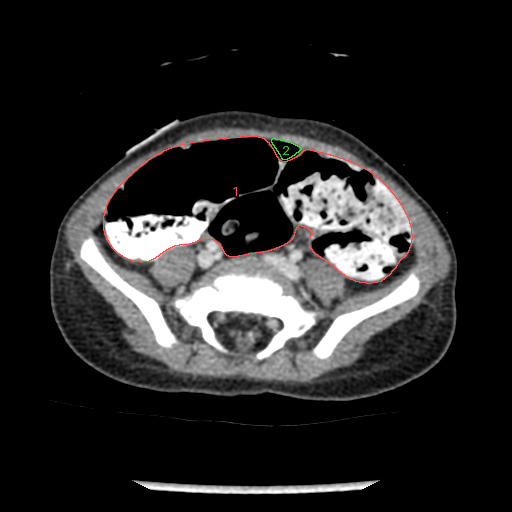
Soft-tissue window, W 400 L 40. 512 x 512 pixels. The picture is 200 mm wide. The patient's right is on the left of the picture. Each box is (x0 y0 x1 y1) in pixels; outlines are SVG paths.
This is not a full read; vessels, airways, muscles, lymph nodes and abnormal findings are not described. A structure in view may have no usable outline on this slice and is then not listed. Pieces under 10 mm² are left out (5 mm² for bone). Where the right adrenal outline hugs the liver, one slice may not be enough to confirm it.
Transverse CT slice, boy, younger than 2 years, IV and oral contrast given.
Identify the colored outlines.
1: large intestine
2: small intestine
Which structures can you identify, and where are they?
- Large intestine: outline M240 136L264 138L281 161L310 149L343 158L372 172L390 189L407 214L412 239L406 255L384 279L366 283L350 279L315 254L309 246L312 232L300 225L293 238L284 245L238 256L226 255L212 239L175 245L155 258L141 262L127 259L111 247L103 230L104 210L113 192L134 170L173 146Z; 45.7 cm²
- Small intestine: (271 138 301 159)
- Bones: outline M90 238L105 262L115 273L130 286L151 298L158 305L163 320L175 340L168 347L158 343L154 331L138 306L81 257L82 245Z; outline M231 274L258 276L272 281L281 287L283 296H291L302 310L313 314L314 322L300 335L289 337L281 347L259 358L257 355L284 328V322L279 317L259 312L212 310L205 318L221 347L217 348L204 338L199 326L188 322L175 303L177 300L190 298L200 288L210 286L216 289L214 281Z; outline M412 274L418 280V289L413 296L358 322L344 334L327 357L320 358L315 354V348L339 316L360 310L381 300L400 286Z
- Skin surface: outline M220 111L310 119L336 126L373 150L430 205L447 230L455 254L456 313L449 345L429 370L395 389L357 400L313 401L276 395L223 397L161 392L122 383L97 371L73 351L56 323L49 288L54 244L67 211L88 187L159 129L179 120Z